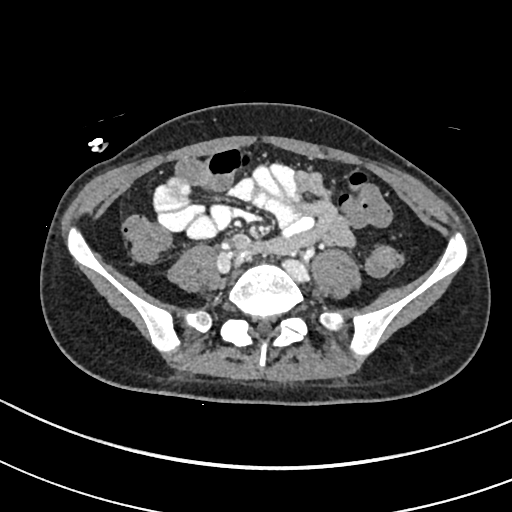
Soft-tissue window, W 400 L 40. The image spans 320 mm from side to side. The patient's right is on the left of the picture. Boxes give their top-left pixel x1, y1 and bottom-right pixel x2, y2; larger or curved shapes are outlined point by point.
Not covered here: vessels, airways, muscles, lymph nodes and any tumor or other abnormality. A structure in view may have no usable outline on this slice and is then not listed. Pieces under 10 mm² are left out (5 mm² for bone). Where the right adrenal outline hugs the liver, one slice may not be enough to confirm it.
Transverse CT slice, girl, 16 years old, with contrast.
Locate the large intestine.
At x1=120 y1=213 x2=172 y2=263; x1=173 y1=148 x2=253 y2=192; x1=336 y1=169 x2=393 y2=228; x1=364 y1=242 x2=405 y2=278; about 28.7 cm² on this slice.
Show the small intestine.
Outline [170, 176, 183, 180, 191, 187, 190, 202, 203, 205, 207, 214, 210, 213, 211, 204, 221, 204, 250, 212, 262, 217, 263, 220, 247, 223, 243, 217, 237, 216, 209, 239, 191, 239, 185, 230, 173, 232, 157, 219, 152, 206, 152, 196, 155, 189]; outline [271, 163, 322, 174, 324, 186, 332, 192, 331, 201, 353, 231, 356, 241, 352, 248, 333, 247, 318, 240, 293, 257, 256, 254, 234, 267, 231, 244, 234, 235, 240, 233, 264, 242, 280, 233, 271, 211, 227, 193, 256, 166]; about 42.1 cm² on this slice.
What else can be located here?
Skeleton: outline [72, 229, 81, 236, 99, 264, 116, 281, 134, 295, 166, 311, 171, 316, 172, 328, 179, 341, 177, 345, 169, 350, 158, 348, 152, 342, 144, 319, 129, 299, 107, 278, 76, 259, 68, 247, 68, 236]; x1=186 y1=312 x2=210 y2=332; x1=221 y1=320 x2=251 y2=346; outline [261, 265, 275, 266, 285, 272, 298, 288, 303, 298, 302, 300, 286, 311, 266, 316, 253, 315, 242, 310, 230, 299, 230, 292, 244, 273]; x1=260 y1=344 x2=265 y2=365; x1=274 y1=318 x2=306 y2=346; x1=321 y1=313 x2=341 y2=328; outline [458, 233, 466, 247, 466, 255, 463, 262, 455, 270, 434, 282, 405, 304, 385, 327, 372, 350, 363, 354, 357, 353, 351, 347, 355, 332, 354, 317, 387, 307, 417, 289, 433, 273, 441, 261, 450, 240]
Outer skin contour: outline [236, 102, 298, 104, 344, 118, 430, 176, 459, 203, 479, 237, 491, 294, 483, 338, 460, 371, 422, 393, 389, 401, 332, 405, 220, 403, 116, 387, 83, 371, 62, 352, 50, 334, 42, 312, 40, 266, 50, 224, 64, 193, 80, 175, 157, 126, 194, 110]